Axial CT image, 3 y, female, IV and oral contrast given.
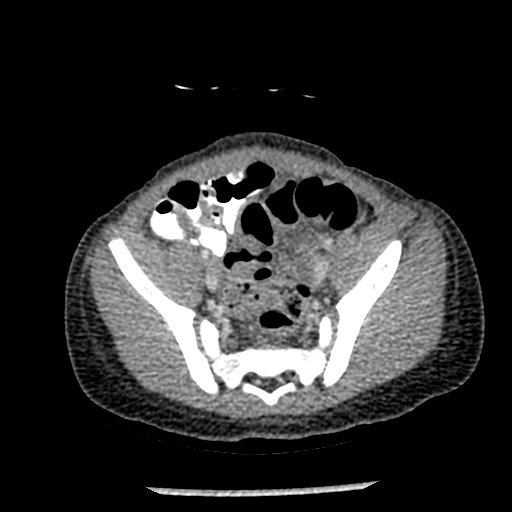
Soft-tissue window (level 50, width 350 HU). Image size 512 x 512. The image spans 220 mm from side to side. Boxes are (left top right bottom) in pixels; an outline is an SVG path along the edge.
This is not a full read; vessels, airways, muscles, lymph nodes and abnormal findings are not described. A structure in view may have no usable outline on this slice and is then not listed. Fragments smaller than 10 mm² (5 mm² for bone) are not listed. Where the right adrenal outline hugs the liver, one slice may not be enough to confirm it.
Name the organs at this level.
Small bowel and large bowel.
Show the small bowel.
Outline M254 159H264L273 165L277 171L275 182L238 207L231 237L218 257L207 248L164 239L153 233L150 214L170 184L185 177L209 178Z; area 12.7 cm².
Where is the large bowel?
Outline M302 174L327 176L348 186L359 201L358 221L344 233L318 223L302 222L292 225L280 235L276 246L279 267L290 279L312 286L313 294L299 330L288 337H274L257 332L251 324L234 319L224 309L220 295L221 260L234 237L240 209L286 178Z; area 22.7 cm².
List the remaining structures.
- Bone: outline M119 238L148 279L168 299L190 309L195 314L192 319V327L197 348L207 360L217 387L214 393L201 388L192 378L179 344L173 332L168 328L167 322L125 277L109 246L112 240Z; outline M395 240L399 241L401 250L394 274L366 314L346 368L332 384L324 382L325 367L308 384L300 380L295 369L289 368L275 375L247 371L234 387L228 386L214 371L212 365L215 361L206 353L201 339L200 326L204 320L217 330L221 355L250 349L308 352L318 349L327 363L337 337L340 318L337 304Z; (243 383 294 404); (319 317 331 347)
- Body surface (skin): outline M244 131L275 132L316 144L348 164L434 203L450 216L471 251L484 306L481 352L473 371L463 383L395 419L296 440L209 442L191 439L118 417L87 396L74 374L64 327L66 277L80 239L94 221L171 161L217 138Z